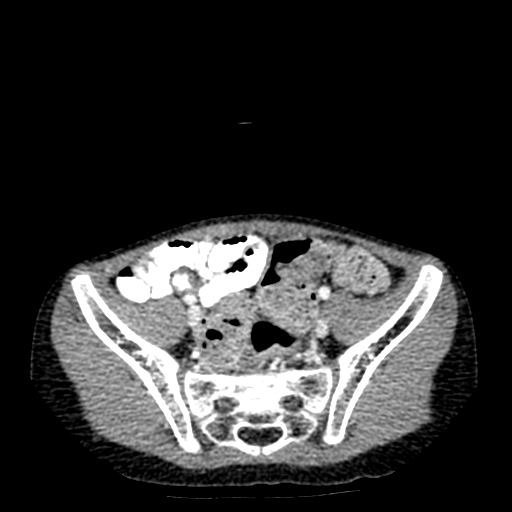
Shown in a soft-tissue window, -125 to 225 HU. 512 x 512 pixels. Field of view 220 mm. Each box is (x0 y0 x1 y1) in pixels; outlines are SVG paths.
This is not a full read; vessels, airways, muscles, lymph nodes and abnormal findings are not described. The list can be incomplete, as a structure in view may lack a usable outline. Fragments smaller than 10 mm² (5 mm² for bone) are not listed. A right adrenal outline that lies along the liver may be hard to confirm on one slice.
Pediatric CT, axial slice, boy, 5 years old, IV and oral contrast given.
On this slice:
- Small intestine: outline M244 232L258 233L269 243L259 275L253 284L232 289L209 306L202 305L194 293L179 290L170 282L149 283L132 264L141 253L167 239L183 237L216 241Z; 11.9 cm²
- Large intestine: outline M124 264H129L136 273L149 285L155 286L169 284L172 288V291L163 297L142 304L134 303L128 300L121 294L116 285V274Z; outline M280 236L348 240L381 260L389 270L391 283L383 293L374 296L358 295L333 282L323 283L317 291L319 311L299 351L265 358L247 371H221L209 362L200 347L201 321L224 296L248 289L259 280L272 244Z; 27.7 cm²
- Bones: outline M82 274L88 275L98 295L123 323L166 352L177 364L176 380L189 413L192 436L198 444L196 451L185 450L140 377L99 338L87 322L72 287V280Z; outline M321 368L330 370L332 381L328 398L319 412L307 409L305 406L309 401L298 393H291L278 400L277 403L283 410L281 412L268 410L259 413H232L240 404L239 401L233 396L221 395L211 401L210 412L199 417L191 411L184 388V379L188 372L239 377Z; (201 414 216 434); outline M239 419L247 422L250 425L240 426L235 434L245 444L249 446L258 447L259 452L256 455L242 451L232 445H221L219 443L235 440L232 431L234 426L238 423Z; outline M279 416H282L280 420L285 425L288 431L284 438L294 439L280 448L268 454H265L262 451V449L266 446L275 443L280 439L283 436L284 431L278 425H262L272 424Z; (301 411 316 425); outline M425 265L435 267L442 274L430 307L414 328L376 366L354 404L343 437L336 443H328L324 437L327 433L332 396L339 381L340 357L395 313L413 289Z
- Skin surface: outline M252 212L318 218L418 248L442 259L459 278L469 302L475 332L477 372L474 385L444 428L394 470L370 479L328 487L190 489L148 483L120 472L91 451L61 421L38 389L31 370L34 325L46 292L67 268L90 256L196 220Z